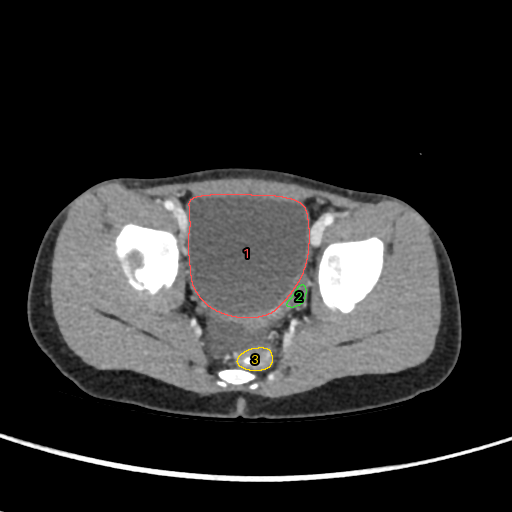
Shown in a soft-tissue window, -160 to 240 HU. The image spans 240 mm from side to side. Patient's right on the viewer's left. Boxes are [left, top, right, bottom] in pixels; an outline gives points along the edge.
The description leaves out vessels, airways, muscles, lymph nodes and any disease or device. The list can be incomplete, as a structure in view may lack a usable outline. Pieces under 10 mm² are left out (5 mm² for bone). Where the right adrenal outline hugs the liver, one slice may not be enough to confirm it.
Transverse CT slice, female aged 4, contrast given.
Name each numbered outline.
1: urinary bladder
2: gonad (ovary)
3: rectum
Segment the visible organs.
| Structure | Location |
|---|---|
| Urinary bladder | outline 210,194 275,195 294,199 305,207 309,228 305,267 291,293 271,313 258,317 227,315 208,306 195,291 188,255 188,203 193,197 |
| Rectum | [236, 347, 272, 370] |
| Uterus and cervix | [241, 315, 275, 327] |
| Gonad (ovary) | [286, 284, 306, 307] |
| Skeleton | outline 129,224 168,232 175,239 178,250 178,265 175,277 169,286 164,284 154,293 151,293 145,288 137,289 129,282 130,278 124,266 127,267 127,272 136,282 135,271 144,265 143,254 137,249 131,249 123,258 120,258 116,251 116,239 123,228; [219, 369, 253, 384]; outline 373,237 383,245 382,266 376,282 350,311 343,312 337,307 328,306 323,300 318,279 319,266 325,250 335,243 362,241 |
| Outer skin contour | outline 216,168 287,172 390,196 419,213 445,248 459,300 459,353 446,378 432,389 389,409 285,422 171,417 94,397 73,384 40,348 28,322 30,279 47,229 71,201 101,182 119,178 157,178 |